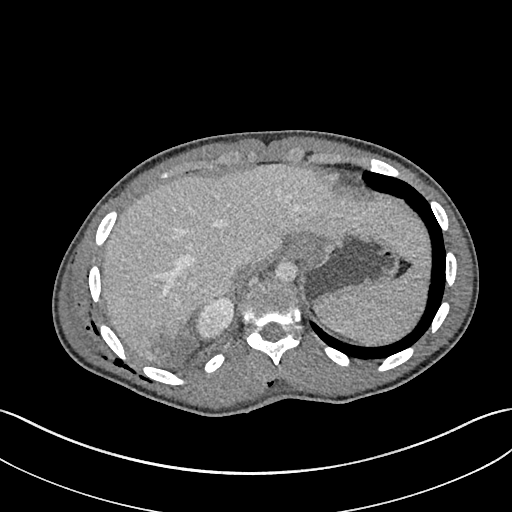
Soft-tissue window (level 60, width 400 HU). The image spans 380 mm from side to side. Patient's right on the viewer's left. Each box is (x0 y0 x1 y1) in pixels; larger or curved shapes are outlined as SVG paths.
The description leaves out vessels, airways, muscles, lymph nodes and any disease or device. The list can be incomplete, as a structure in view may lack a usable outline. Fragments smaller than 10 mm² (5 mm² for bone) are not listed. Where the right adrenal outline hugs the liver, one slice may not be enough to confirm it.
CT, axial slice, 15 y, boy, with contrast.
On this slice:
The liver is at outline M274 164L310 169L333 190L382 194L406 203L418 217L429 240V285L421 271L406 261L390 240L374 231L352 227L327 237L296 235L266 257L239 271L227 290L208 299L195 312L191 329L199 346L179 369L162 367L130 350L110 316L103 293L108 242L121 216L148 192L185 176Z. The right kidney is at (194 296 234 340). Vertebral canal at (262 321 282 341). Esophagus: (284 236 321 260). Stomach at outline M345 231L367 232L388 242L398 256L395 274L370 287L317 303H306L299 289L302 264L327 240Z. The spleen is at outline M412 267L426 284L423 308L412 328L393 340L383 343L356 341L328 328L312 309L314 306L394 280Z. The left lung is at outline M366 172L396 178L418 192L429 205L441 229L445 251L443 293L431 322L409 346L385 357L349 355L329 345L314 329L316 326L328 336L344 344L362 348H379L394 344L407 336L418 325L426 310L432 283V240L428 228L420 215L402 197L371 187L363 177Z. Heart at (321 170 343 188). Bone: (88 266 100 301); outline M111 212H115L116 214L114 224L107 237L102 243L98 244L96 242V232L98 226L104 217Z; outline M103 325L108 327L119 340L124 351V359L120 357L106 343L102 337L100 328Z; outline M145 367H154L168 371L180 379L182 383L173 385L152 379L145 374L143 370Z; (162 173 169 178); (205 354 223 372); outline M250 311L254 318L257 320L268 313H277L285 315L291 311V322L282 325L276 321H269L262 326H258L253 318L250 317L247 320L245 319V314Z; outline M255 331H257L261 338L265 341L273 343L290 335L295 340H298V343L297 345L285 350L276 364L269 355L261 350L253 348L247 342L246 339L250 334Z; (293 309 300 321); outline M327 347L333 348L344 354L348 359L347 365H340L331 359L325 351Z; (371 159 398 175); outline M408 348H411L413 351L412 354L404 362L387 370L381 371L379 369V367L388 357Z; outline M433 201L438 203L446 213L448 219V225L446 229L442 228L432 210L431 203Z; outline M445 302L449 306L448 312L440 326L433 332L432 322L440 306Z; (446 253 456 285). The body surface (skin) is at outline M274 130L328 132L382 146L418 166L443 189L467 227L479 277L473 313L455 344L413 378L380 393L342 403L282 399L243 413L219 416L201 415L161 403L97 375L75 361L62 345L54 326V284L68 247L100 199L133 168L174 146L210 136Z.